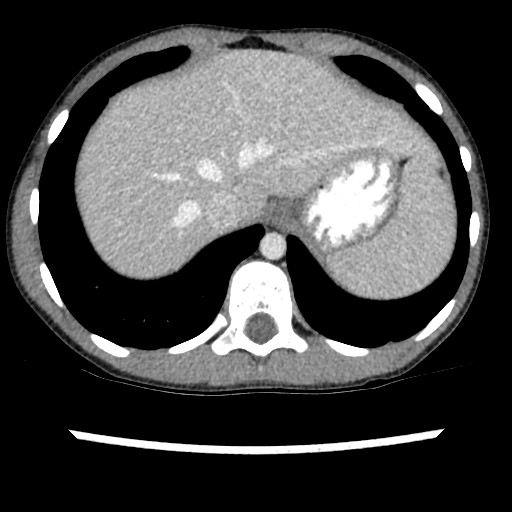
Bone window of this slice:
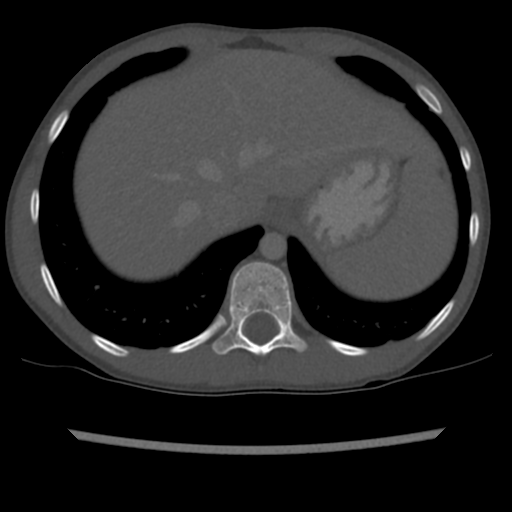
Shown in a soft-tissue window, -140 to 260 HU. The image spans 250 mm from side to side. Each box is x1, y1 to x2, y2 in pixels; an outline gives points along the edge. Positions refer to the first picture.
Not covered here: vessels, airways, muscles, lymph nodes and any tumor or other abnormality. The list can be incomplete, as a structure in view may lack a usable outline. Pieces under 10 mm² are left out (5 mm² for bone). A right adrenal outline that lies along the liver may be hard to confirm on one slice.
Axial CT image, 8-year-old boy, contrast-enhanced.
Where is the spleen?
Outline [413, 156, 429, 163, 451, 194, 456, 219, 449, 257, 429, 283, 407, 295, 377, 299, 350, 291, 330, 273, 326, 257, 369, 238, 387, 222, 400, 200, 404, 165].
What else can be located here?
Right lung: outline [169, 48, 185, 49, 187, 54, 176, 65, 144, 75, 109, 95, 79, 144, 73, 163, 71, 191, 79, 224, 91, 251, 118, 278, 144, 284, 177, 276, 211, 244, 222, 238, 253, 226, 260, 226, 263, 234, 257, 246, 231, 270, 223, 300, 202, 331, 174, 345, 147, 349, 121, 345, 91, 331, 68, 308, 44, 258, 40, 241, 40, 180, 48, 151, 78, 101, 131, 58]
Liver: outline [235, 51, 283, 52, 315, 60, 356, 92, 407, 119, 435, 148, 440, 166, 415, 153, 398, 159, 384, 147, 357, 149, 339, 158, 300, 195, 266, 194, 259, 217, 249, 224, 241, 222, 239, 198, 228, 189, 218, 188, 207, 197, 202, 212, 205, 223, 217, 234, 197, 247, 179, 266, 153, 277, 139, 277, 116, 270, 104, 260, 92, 242, 77, 188, 78, 163, 90, 134, 113, 102, 129, 88, 182, 76, 216, 56]
Spinal canal: outline [258, 313, 268, 314, 273, 321, 275, 329, 275, 333, 263, 343, 257, 343, 253, 341, 247, 333, 247, 327, 250, 320]
Esophagus: outline [271, 199, 289, 201, 292, 204, 292, 217, 285, 223, 278, 226, 269, 224, 265, 217, 266, 207, 269, 200]
Left lung: outline [343, 56, 364, 56, 392, 70, 445, 125, 457, 147, 471, 203, 467, 259, 454, 293, 414, 333, 372, 346, 333, 339, 308, 322, 296, 300, 288, 268, 289, 238, 297, 239, 325, 277, 344, 294, 365, 302, 395, 302, 429, 288, 450, 265, 458, 243, 458, 203, 452, 172, 438, 142, 402, 101, 345, 71, 337, 62]
Stomach: outline [369, 148, 385, 149, 399, 162, 397, 202, 371, 235, 321, 253, 297, 219, 294, 200, 318, 184, 339, 160]
Bones: x1=29 y1=189 x2=38 y2=223; x1=39 y1=264 x2=62 y2=306; x1=48 y1=110 x2=67 y2=142; x1=91 y1=335 x2=128 y2=356; outline [219, 314, 221, 314, 225, 318, 226, 324, 220, 327, 203, 343, 182, 353, 170, 353, 169, 350, 172, 347, 186, 342, 205, 331, 215, 321]; outline [256, 261, 271, 264, 285, 275, 292, 302, 291, 328, 306, 343, 307, 347, 303, 351, 277, 347, 265, 355, 256, 355, 243, 348, 234, 348, 225, 354, 217, 354, 212, 349, 212, 344, 230, 325, 228, 309, 232, 279, 242, 266] with a hole [257, 311, 270, 314, 279, 330, 261, 345, 251, 341, 242, 331, 246, 319]; x1=326 y1=340 x2=367 y2=356; x1=416 y1=84 x2=442 y2=113; outline [452, 300, 454, 301, 454, 304, 447, 317, 429, 335, 417, 340, 416, 337, 432, 319]; x1=460 y1=147 x2=471 y2=170; x1=470 y1=212 x2=480 y2=245
Skin surface: outline [183, 24, 249, 29, 320, 27, 352, 32, 382, 43, 414, 61, 433, 78, 453, 105, 471, 136, 481, 163, 488, 210, 487, 240, 479, 276, 461, 319, 435, 349, 407, 372, 352, 389, 323, 392, 260, 389, 181, 393, 145, 387, 118, 379, 87, 361, 62, 341, 21, 295, 4, 248, 3, 221, 15, 177, 42, 122, 70, 83, 100, 55, 144, 34]